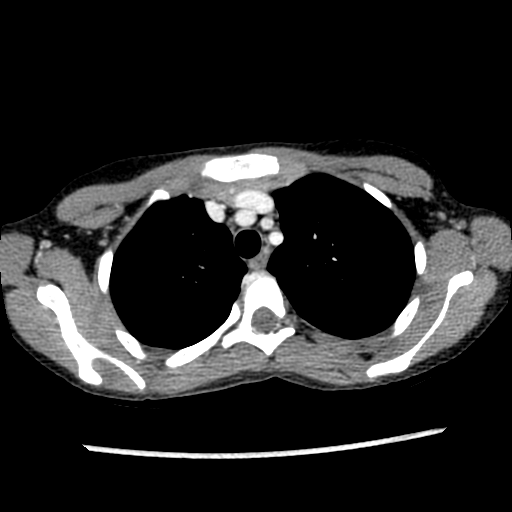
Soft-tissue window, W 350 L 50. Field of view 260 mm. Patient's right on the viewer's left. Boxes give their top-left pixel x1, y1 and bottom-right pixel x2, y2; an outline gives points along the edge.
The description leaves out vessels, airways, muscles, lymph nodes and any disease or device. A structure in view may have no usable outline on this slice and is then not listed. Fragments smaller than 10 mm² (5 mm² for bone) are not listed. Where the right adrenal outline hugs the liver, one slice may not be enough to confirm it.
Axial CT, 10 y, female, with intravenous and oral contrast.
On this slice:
- Vertebral canal: x1=252 y1=308 x2=276 y2=332
- Right lung: outline [180, 196, 198, 200, 209, 219, 229, 231, 233, 242, 245, 230, 255, 232, 259, 237, 259, 249, 250, 257, 239, 256, 246, 269, 229, 313, 220, 325, 202, 339, 184, 347, 150, 345, 129, 330, 116, 309, 110, 290, 112, 264, 120, 246, 148, 209, 157, 202]; area 39.9 cm²
- Left lung: outline [313, 174, 331, 176, 368, 194, 397, 219, 411, 243, 415, 273, 405, 304, 391, 323, 370, 335, 342, 337, 314, 325, 297, 312, 268, 269, 272, 254, 284, 241, 274, 194]; area 45.6 cm²
- Esophagus: x1=247 y1=246 x2=270 y2=270
- Bone: outline [48, 285, 55, 286, 64, 294, 76, 331, 86, 342, 106, 356, 114, 358, 130, 367, 143, 380, 144, 385, 142, 388, 118, 365, 106, 357, 96, 356, 92, 357, 89, 361, 92, 369, 101, 378, 99, 383, 90, 383, 80, 377, 78, 363, 62, 336, 56, 314, 37, 297, 38, 289]; x1=98 y1=253 x2=112 y2=290; x1=117 y1=331 x2=143 y2=358; x1=150 y1=190 x2=168 y2=201; outline [235, 304, 240, 312, 239, 317, 219, 335, 217, 340, 212, 345, 198, 356, 186, 363, 174, 367, 168, 364, 168, 360, 180, 350, 200, 342, 217, 330, 226, 321, 230, 315, 232, 307]; x1=204 y1=154 x2=278 y2=181; outline [258, 277, 267, 277, 274, 280, 281, 295, 284, 313, 282, 316, 279, 316, 264, 305, 258, 307, 251, 316, 251, 330, 255, 334, 275, 334, 285, 328, 293, 329, 293, 333, 284, 338, 268, 354, 256, 345, 243, 340, 236, 341, 226, 347, 222, 344, 224, 337, 240, 326, 244, 312, 246, 292]; x1=364 y1=184 x2=390 y2=205; outline [465, 271, 471, 273, 473, 276, 472, 280, 468, 284, 460, 286, 452, 294, 448, 301, 447, 309, 442, 320, 412, 356, 407, 366, 400, 371, 391, 371, 369, 376, 367, 371, 372, 366, 392, 360, 404, 354, 421, 340, 433, 325, 442, 310, 446, 300, 450, 279, 455, 275]; outline [414, 299, 418, 301, 418, 304, 413, 317, 405, 329, 402, 332, 396, 334, 396, 322, 398, 317, 407, 305]; x1=414 y1=243 x2=425 y2=273
- Body surface (skin): outline [339, 138, 373, 139, 407, 148, 424, 158, 457, 198, 510, 220, 510, 298, 486, 330, 455, 358, 410, 379, 360, 390, 323, 391, 267, 380, 197, 396, 128, 401, 93, 395, 70, 385, 35, 360, 17, 341, 1, 301, 1, 226, 37, 211, 76, 177, 104, 164, 144, 154, 251, 142, 310, 142]